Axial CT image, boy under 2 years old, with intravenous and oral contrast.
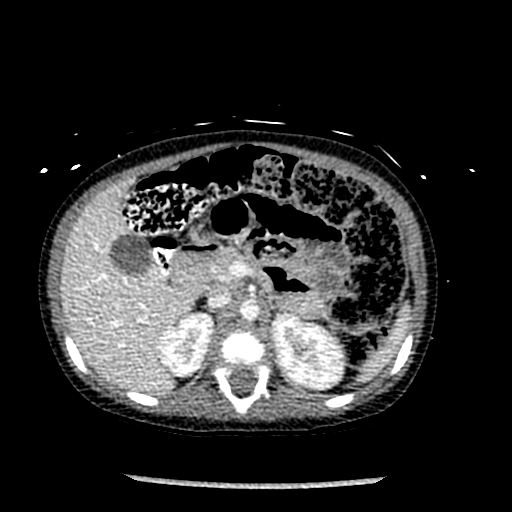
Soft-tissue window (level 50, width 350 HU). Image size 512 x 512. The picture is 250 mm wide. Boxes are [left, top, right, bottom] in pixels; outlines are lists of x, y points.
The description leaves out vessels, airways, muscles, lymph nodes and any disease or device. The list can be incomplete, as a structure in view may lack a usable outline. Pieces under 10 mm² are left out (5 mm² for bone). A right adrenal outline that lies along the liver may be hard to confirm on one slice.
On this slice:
| Structure | Location |
|---|---|
| Liver | outline 127,178 133,178 133,181 119,201 119,226 105,248 108,265 121,277 134,282 153,275 195,300 194,307 182,313 175,322 166,324 155,341 155,359 176,382 166,391 133,391 103,378 75,345 62,311 60,274 72,229 93,198 |
| Gallbladder | [107, 232, 154, 280] |
| Large intestine | outline 239,143 269,146 357,177 375,187 395,210 405,240 409,286 386,338 357,371 346,366 342,348 325,322 330,303 350,262 343,243 344,231 318,213 258,191 243,190 222,197 210,204 179,234 178,245 169,258 168,280 155,274 154,255 148,240 121,226 121,201 140,177 |
| Right kidney | outline 193,311 209,314 213,320 213,331 201,363 195,372 186,378 178,377 168,372 159,362 155,354 155,346 167,326 176,325 183,315 |
| Duodenum | [169, 242, 220, 293] |
| Stomach | [185, 218, 212, 241] |
| Pancreas | outline 232,245 240,248 246,254 243,259 232,260 227,265 227,270 238,279 238,286 233,290 214,295 209,294 204,289 204,277 208,264 210,260 222,249 |
| Small intestine | outline 245,191 284,201 341,229 348,262 323,319 306,320 293,311 280,310 260,283 248,253 239,245 226,243 214,234 208,217 211,205 |
| Spinal canal | [227, 364, 258, 393] |
| Left kidney | outline 281,312 290,312 304,322 319,324 330,333 339,346 344,360 344,373 339,382 326,389 313,390 297,384 284,373 274,351 270,327 273,317 |
| Spleen | outline 406,303 409,303 410,305 410,317 407,331 399,348 391,359 371,379 365,383 358,381 356,376 373,353 386,341 400,308 |
| Bones | [66, 337, 86, 371]; [128, 392, 157, 405]; outline 260,366 265,366 268,370 265,384 265,389 268,396 267,397 264,393 261,393 244,412 240,412 236,409 233,403 220,388 219,381 214,373 220,368 225,368 225,370 229,372 225,374 224,377 230,387 230,392 233,396 241,400 250,397 254,393 256,384 259,379 258,372; [222, 332, 263, 363]; [326, 394, 352, 407]; [392, 336, 411, 373] |
| Skin surface | outline 228,128 310,133 356,145 385,162 402,180 421,209 433,240 438,271 433,329 413,380 403,394 380,413 307,431 174,430 140,423 100,409 75,389 58,364 41,318 38,268 44,237 62,202 90,172 130,149 177,134 |